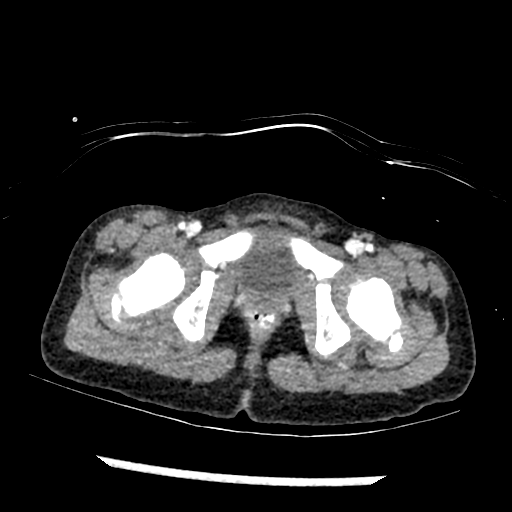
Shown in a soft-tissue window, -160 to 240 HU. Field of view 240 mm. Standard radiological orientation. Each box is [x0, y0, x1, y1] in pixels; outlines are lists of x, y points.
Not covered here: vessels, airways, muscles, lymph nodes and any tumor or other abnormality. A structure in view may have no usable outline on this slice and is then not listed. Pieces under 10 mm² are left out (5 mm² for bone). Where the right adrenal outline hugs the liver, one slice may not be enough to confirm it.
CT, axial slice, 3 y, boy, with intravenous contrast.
On this slice:
Upper right femur at outline 159,253 173,258 181,269 184,279 181,292 151,310 114,319 111,311 111,298 114,288 133,274 148,259. Bladder at outline 259,228 279,229 288,233 293,255 301,267 301,280 293,291 255,291 243,287 239,282 236,275 236,264 249,250 253,241 253,233. The prostate gland is at [241, 290, 288, 311]. Rectum: [243, 310, 279, 331]. The upper left femur is at outline 369,277 384,280 390,286 395,312 401,319 400,334 402,345 392,353 389,352 388,344 385,340 378,339 363,330 352,319 346,309 346,302 353,287 359,281. Remaining bones: outline 204,270 213,272 217,275 217,277 214,280 212,295 206,312 204,334 200,339 190,341 184,337 176,325 173,319 173,313 200,284 201,273; outline 238,232 247,232 252,237 249,247 241,256 234,260 226,261 223,266 219,263 215,267 212,267 206,263 199,252 200,248 220,241; outline 293,238 299,238 306,241 318,251 339,261 342,264 342,266 333,276 318,280 315,274 310,269 302,266 296,259 291,244; [315, 283, 350, 356]. The body surface (skin) is at outline 256,193 319,205 358,226 417,244 440,256 459,282 472,326 475,363 465,389 450,401 398,419 341,427 296,427 268,425 241,417 219,419 173,411 72,382 49,368 41,348 44,321 70,253 94,220 123,206 145,204 192,210.